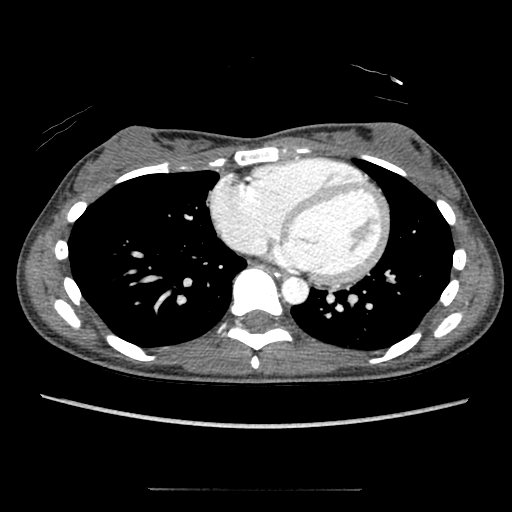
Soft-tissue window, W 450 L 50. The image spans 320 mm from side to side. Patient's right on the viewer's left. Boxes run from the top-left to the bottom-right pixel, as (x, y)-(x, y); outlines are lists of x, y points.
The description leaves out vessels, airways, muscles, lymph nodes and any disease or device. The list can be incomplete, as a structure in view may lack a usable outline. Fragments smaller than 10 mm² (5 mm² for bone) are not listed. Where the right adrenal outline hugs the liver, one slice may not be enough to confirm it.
CT, axial slice, female aged 15, with intravenous and oral contrast.
Structures:
| Organ or tissue | Where |
|---|---|
| Right breast | outline (129, 128) (194, 131) (211, 136) (220, 142) (220, 145) (196, 153) (155, 156) (126, 163) (98, 177) (66, 200) (70, 180) (79, 162) (97, 147) |
| Right lung | outline (194, 169) (212, 169) (218, 173) (219, 179) (209, 197) (211, 218) (219, 236) (245, 258) (247, 265) (233, 281) (227, 314) (211, 332) (176, 347) (146, 349) (109, 331) (86, 307) (67, 267) (68, 230) (91, 201) (115, 184) (146, 174) |
| Heart | outline (301, 157) (328, 157) (353, 166) (377, 187) (386, 202) (389, 227) (383, 251) (364, 274) (348, 283) (314, 284) (288, 269) (236, 251) (223, 242) (212, 221) (210, 192) (221, 177) (235, 170) |
| Spinal canal | (245, 309)-(270, 332) |
| Esophagus | (269, 268)-(287, 282) |
| Left lung | outline (360, 160) (400, 176) (429, 199) (446, 222) (453, 245) (449, 279) (436, 301) (408, 334) (382, 347) (316, 337) (303, 329) (292, 315) (292, 308) (303, 304) (312, 289) (325, 293) (329, 309) (322, 315) (326, 319) (332, 316) (333, 311) (344, 311) (344, 304) (336, 296) (339, 292) (347, 293) (343, 302) (352, 309) (360, 299) (352, 288) (371, 275) (386, 249) (390, 237) (390, 204) (378, 183) (359, 166) (357, 162) with a hole (388, 268) (396, 274) (396, 284) (385, 281) (383, 272) with a hole (366, 301) (374, 305) (372, 310) (363, 307) |
| Left breast | outline (362, 123) (394, 123) (418, 134) (456, 174) (463, 191) (462, 204) (454, 202) (422, 174) (399, 159) (370, 150) (296, 136) (300, 132) (323, 126) |
| Bones | outline (58, 300) (64, 301) (72, 309) (79, 321) (79, 325) (77, 327) (71, 325) (58, 313) (54, 306) (55, 302); (55, 241)-(67, 259); (64, 278)-(80, 303); (68, 202)-(85, 221); outline (109, 336) (115, 336) (133, 344) (146, 355) (152, 358) (150, 360) (143, 361) (134, 359) (122, 353) (108, 342); outline (163, 163) (167, 165) (167, 169) (165, 171) (145, 173) (119, 181) (119, 178) (128, 172) (139, 168) (154, 166); (212, 159)-(223, 165); outline (233, 328) (240, 328) (253, 334) (262, 334) (269, 330) (280, 328) (286, 331) (289, 334) (290, 338) (271, 342) (258, 349) (255, 349) (231, 337) (228, 333); (232, 268)-(280, 315); (235, 148)-(277, 165); (251, 357)-(258, 367); (298, 148)-(306, 153); outline (365, 156) (372, 156) (389, 162) (400, 168) (404, 173) (400, 174) (383, 167) (368, 160) (365, 158); outline (413, 334) (418, 334) (419, 338) (409, 349) (390, 359) (379, 361) (376, 363) (372, 362) (373, 359) (383, 357) (392, 346); outline (452, 314) (459, 314) (461, 316) (459, 322) (444, 335) (436, 336) (435, 332) (440, 324) (448, 316); (437, 200)-(455, 223); outline (453, 280) (457, 282) (457, 292) (449, 303) (444, 304) (440, 298) (441, 295) (446, 287); (453, 250)-(465, 269) |
| Skin surface | outline (333, 122) (401, 124) (429, 144) (463, 184) (495, 245) (503, 272) (499, 310) (484, 334) (467, 349) (433, 369) (385, 381) (330, 385) (201, 385) (139, 379) (96, 367) (50, 343) (29, 322) (16, 287) (18, 258) (24, 241) (69, 171) (116, 133) (133, 126) (145, 126) (253, 138) (297, 126) |